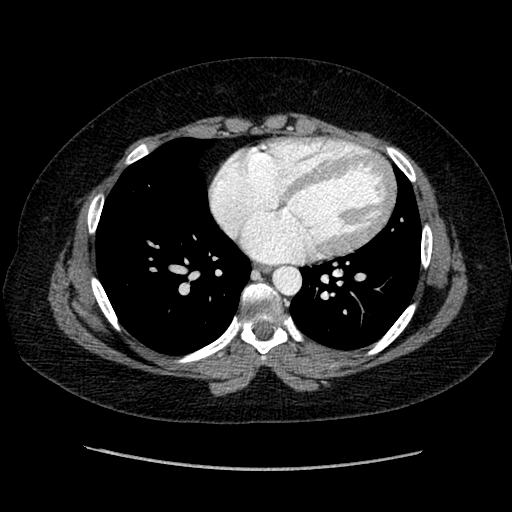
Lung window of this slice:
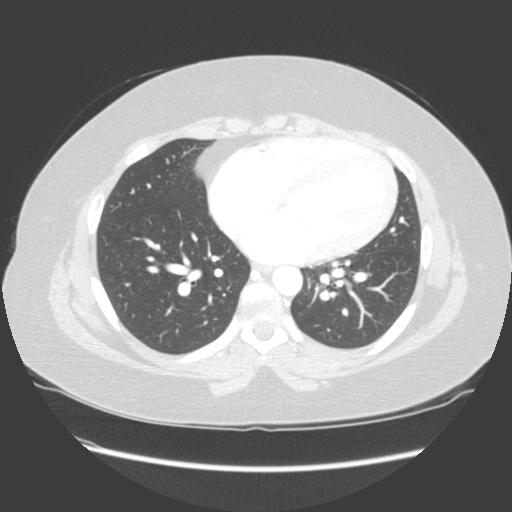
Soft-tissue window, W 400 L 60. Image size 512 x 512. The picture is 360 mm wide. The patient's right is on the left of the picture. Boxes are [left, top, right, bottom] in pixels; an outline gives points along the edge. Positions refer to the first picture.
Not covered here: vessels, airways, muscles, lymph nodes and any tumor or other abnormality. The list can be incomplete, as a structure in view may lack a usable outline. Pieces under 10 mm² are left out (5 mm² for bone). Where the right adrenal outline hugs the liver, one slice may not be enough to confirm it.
CT, axial slice, 13 y, boy, IV and oral contrast given.
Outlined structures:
Spinal canal at [255, 323, 272, 338]. Right lung at outline 179,138 211,141 195,161 195,173 205,185 209,215 247,259 249,276 239,292 231,320 220,335 186,353 163,353 135,337 116,314 98,273 96,232 104,205 123,172 161,146 with a hole 146,238 158,243 160,248 151,248 144,241 with a hole 208,247 213,255 220,258 215,262 207,256 with a hole 183,255 190,261 192,269 202,272 186,296 177,292 177,285 184,277 165,268 168,263 182,264 with a hole 149,265 154,265 158,271 154,274 149,272 with a hole 217,267 223,272 218,278 213,274. Left lung at outline 397,170 403,173 411,186 421,232 419,267 413,292 397,318 374,341 350,348 325,345 307,335 290,312 292,300 304,282 301,270 328,264 331,268 328,273 319,275 313,297 319,294 321,300 329,300 336,296 336,292 328,290 328,285 332,283 337,288 345,285 359,307 359,325 362,325 367,312 345,278 345,267 350,264 346,257 376,237 390,221 398,200 with a hole 356,271 365,271 369,275 362,282 354,282 352,276 with a hole 384,282 386,284 382,288 382,294 371,289. The heart is at outline 293,135 330,136 371,148 387,161 396,181 395,202 383,226 355,249 316,263 278,264 257,259 220,227 208,199 216,172 232,154 263,139. The esophagus is at [253, 263, 272, 273]. Bones at outline 100,192 103,192 105,195 103,197 103,203 101,206 101,211 99,214 97,224 94,231 91,232 88,226 88,211 92,201; outline 93,279 98,281 101,285 115,314 116,322 119,328 118,329 106,317 100,307 92,289; outline 142,144 146,147 147,153 129,163 127,162 126,158; outline 235,317 239,325 235,334 224,346 202,358 185,362 180,361 217,340 227,330; outline 249,322 251,322 251,331 255,336 255,339 258,341 269,341 274,336 278,328 282,329 286,333 286,339 281,343 271,347 265,353 261,353 253,345 245,341 241,336 243,331 243,325; outline 259,283 271,288 275,293 274,294 271,292 268,296 259,297 257,299 258,315 254,317 250,314 252,308 250,299 248,297 244,299 243,294 246,288 253,284 255,285; [284, 318, 300, 340]; outline 412,305 414,307 413,313 404,328 382,349 375,353 369,353 383,338 405,310; outline 388,148 394,149 408,161 415,174 414,180 411,180 397,165 388,153; [421, 226, 432, 266]. Skin surface at outline 250,56 308,58 362,72 432,116 467,150 484,173 497,198 510,237 510,294 490,354 456,385 402,409 352,419 237,425 159,423 127,417 81,401 35,371 22,357 2,298 1,284 16,249 24,203 49,161 80,129 138,86 187,66.